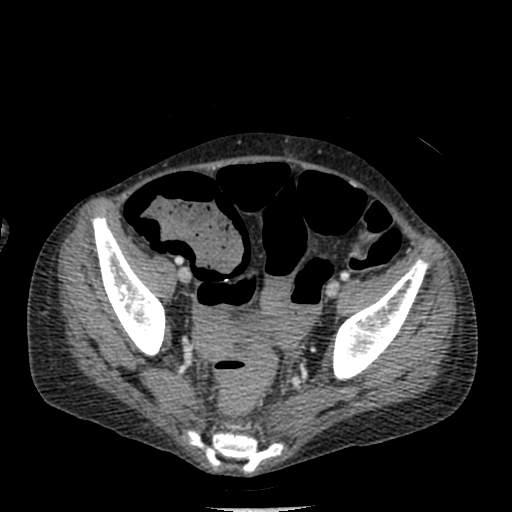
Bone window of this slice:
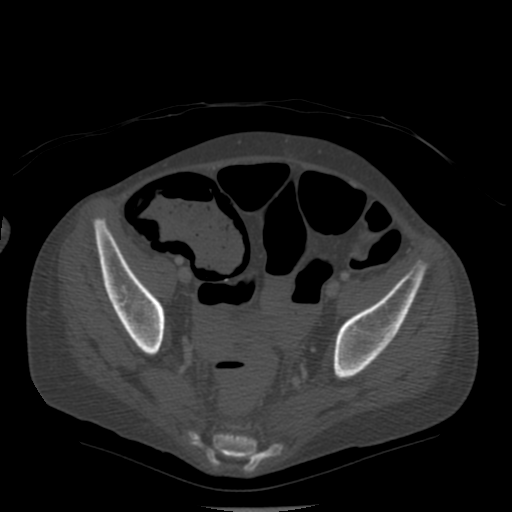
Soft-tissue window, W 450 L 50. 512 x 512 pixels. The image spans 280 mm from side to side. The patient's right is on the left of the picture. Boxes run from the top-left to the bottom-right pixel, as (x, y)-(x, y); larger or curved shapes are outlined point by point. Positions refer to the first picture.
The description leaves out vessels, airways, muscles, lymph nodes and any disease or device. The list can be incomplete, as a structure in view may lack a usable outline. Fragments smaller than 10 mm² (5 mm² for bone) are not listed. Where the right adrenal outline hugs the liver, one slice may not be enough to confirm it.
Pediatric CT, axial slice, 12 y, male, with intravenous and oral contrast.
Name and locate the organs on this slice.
- Large bowel: outline (250, 161) (293, 163) (339, 176) (381, 202) (403, 237) (399, 250) (386, 264) (341, 269) (328, 278) (323, 287) (321, 310) (305, 339) (276, 363) (274, 375) (257, 402) (246, 411) (231, 415) (218, 408) (214, 370) (198, 357) (194, 348) (191, 333) (192, 275) (187, 262) (178, 256) (158, 253) (146, 245) (124, 219) (122, 205) (136, 189) (162, 174) (213, 170); area 114.2 cm²
- Bone: outline (97, 218) (104, 219) (130, 269) (163, 308) (165, 318) (163, 339) (154, 354) (146, 353) (136, 345) (108, 298) (94, 232) (94, 221); (190, 432)-(200, 445); outline (218, 434) (229, 434) (233, 436) (244, 436) (250, 438) (255, 442) (255, 448) (259, 452) (266, 450) (274, 444) (280, 445) (281, 449) (276, 455) (272, 455) (262, 459) (251, 470) (247, 470) (245, 468) (249, 461) (247, 457) (228, 456) (223, 454) (219, 450) (214, 449) (213, 454) (217, 461) (217, 463) (214, 464) (208, 458) (207, 451) (214, 448) (214, 437); outline (418, 261) (425, 264) (425, 270) (415, 297) (395, 336) (362, 370) (350, 377) (338, 377) (334, 372) (334, 347) (340, 327) (349, 318) (383, 297)
- Body surface (skin): outline (248, 132) (314, 138) (356, 154) (384, 176) (456, 254) (473, 297) (477, 363) (467, 395) (446, 418) (391, 441) (343, 449) (256, 477) (235, 478) (206, 473) (174, 455) (66, 413) (43, 397) (30, 371) (26, 317) (33, 269) (52, 230) (88, 196) (198, 144)